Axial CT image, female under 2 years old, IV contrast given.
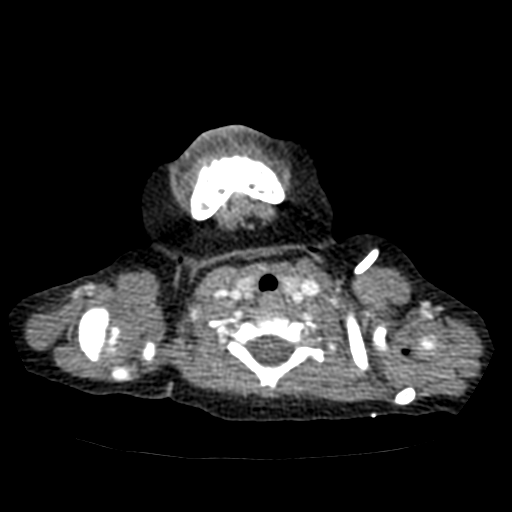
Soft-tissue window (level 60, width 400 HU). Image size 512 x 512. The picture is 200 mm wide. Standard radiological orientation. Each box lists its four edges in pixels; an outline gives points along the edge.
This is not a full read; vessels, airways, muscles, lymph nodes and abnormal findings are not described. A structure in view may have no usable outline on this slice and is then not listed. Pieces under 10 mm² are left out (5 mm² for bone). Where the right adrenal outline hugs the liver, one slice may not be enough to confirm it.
Structures:
[{"structure": "spinal canal", "location": ["outline (265, 337) (278, 338) (283, 342) (285, 346) (285, 353) (283, 357) (276, 363) (263, 362) (258, 358) (256, 354) (257, 342)"]},
{"structure": "esophagus", "location": ["left=258, top=292, right=284, bottom=309"]},
{"structure": "bones", "location": ["outline (93, 308) (103, 308) (108, 314) (104, 341) (98, 354) (98, 358) (95, 361) (91, 360) (86, 355) (81, 348) (79, 341) (80, 321) (83, 315)", "outline (236, 312) (241, 314) (235, 321) (224, 323) (223, 325) (226, 328) (237, 331) (238, 327) (244, 323) (248, 322) (256, 326) (262, 320) (276, 317) (286, 319) (289, 323) (301, 323) (304, 326) (300, 330) (300, 339) (296, 342) (289, 341) (276, 334) (265, 333) (243, 343) (242, 345) (260, 365) (271, 368) (280, 366) (291, 357) (296, 348) (301, 346) (320, 349) (323, 352) (323, 360) (319, 362) (309, 355) (282, 375) (273, 387) (261, 385) (256, 374) (232, 354) (225, 344) (218, 342) (216, 328) (209, 324) (212, 320) (234, 319)", "outline (349, 316) (353, 317) (359, 328) (367, 358) (367, 366) (365, 369) (361, 369) (355, 363) (351, 353) (347, 328) (347, 320)", "left=374, top=326, right=385, bottom=349", "left=395, top=388, right=415, bottom=404"]},
{"structure": "skin surface", "location": ["outline (227, 127) (242, 128) (268, 137) (291, 138) (303, 144) (315, 159) (321, 183) (333, 207) (335, 225) (342, 233) (372, 232) (391, 240) (424, 277) (482, 317) (493, 350) (473, 391) (457, 412) (305, 422) (227, 421) (168, 399) (84, 393) (35, 375) (26, 368) (9, 323) (12, 307) (29, 294) (94, 272) (139, 244) (143, 237) (140, 195) (149, 174) (162, 162) (178, 159) (207, 133)"]}]